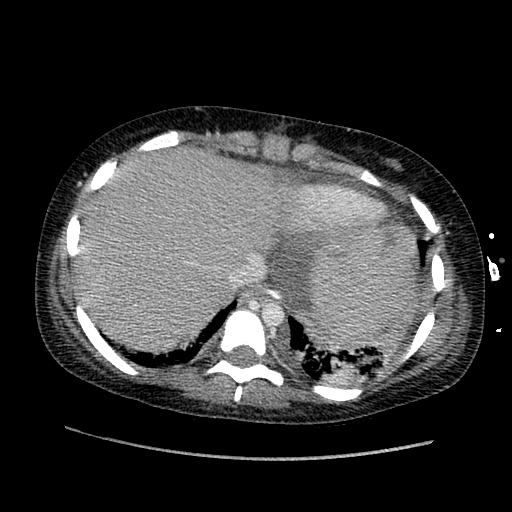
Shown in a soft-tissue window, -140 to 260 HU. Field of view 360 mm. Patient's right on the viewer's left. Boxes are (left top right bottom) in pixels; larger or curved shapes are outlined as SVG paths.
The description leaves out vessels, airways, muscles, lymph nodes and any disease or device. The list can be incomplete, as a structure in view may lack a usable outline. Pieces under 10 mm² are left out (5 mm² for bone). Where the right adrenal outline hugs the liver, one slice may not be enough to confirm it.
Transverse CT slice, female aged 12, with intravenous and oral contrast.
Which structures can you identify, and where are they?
Liver: outline M171 147L200 150L239 164L271 170L285 181L286 192L271 249L240 279L189 339L166 351L153 352L120 341L86 314L74 289V265L84 217L106 182L130 162Z; outline M381 226L385 229V240L379 254L365 271L357 275L328 277L316 282L312 281L313 259L321 241L326 238L356 234Z
Right lung: outline M194 346L197 348V350L189 359L167 365L155 367L146 366L138 363L134 359V357L140 352L156 355L167 354L177 350H185Z; outline M221 311L225 312V318L222 324L209 337L206 339H201L200 338L203 331L214 317Z
Spinal canal: outline M239 345L249 346L253 349L257 357L256 360L249 367L243 369L237 367L231 362L229 357L232 350Z
Esophagus: outline M266 284H272L280 288L283 292V298L281 300H278L262 295L259 292L258 288Z
Left lung: outline M291 319L301 324L308 339L317 350L332 355L329 371L322 373L317 378L310 376L305 371L302 365L304 354L301 351L293 349L290 345L289 321Z; (340 353 349 358); (361 362 376 373); (419 244 425 264)
Heart: outline M312 184L335 185L356 190L381 201L385 213L375 225L349 233L325 234L296 226L292 215L294 206L300 193Z
Spleen: outline M394 223L405 226L415 244L416 275L411 299L383 331L368 337L342 335L319 317L314 306L313 289L321 282L360 276L371 269L382 255Z
Left breast: outline M363 133L374 134L395 142L427 160L440 174L439 186L430 192H418L358 163L352 155L351 146L355 139Z
Bones: outline M73 216H76V219L80 226V231L75 253L74 255H71L66 247V232L68 224Z; outline M78 306L90 319V321L102 339L136 373L131 374L122 371L98 351L86 335L78 320L76 313V308Z; outline M107 162H115V169L113 174L101 186L96 189H91L89 185L94 175Z; outline M171 132H175L178 137V141L175 145H170L152 150L140 149L146 142Z; outline M222 360L226 361L233 366L240 368L261 364L269 370L278 373L282 378V383L278 385L265 377H255L248 381L238 382L226 373L218 371H208Z; outline M239 310H244L251 318L262 325L264 332L265 351L261 355L258 354L252 347L246 344L235 346L229 351H225L221 347L226 322L234 312Z; (234 386 242 400); outline M326 385L329 387H335L340 389H358L360 390V392L354 398L348 400H332L325 398L314 390L315 386Z; (361 171 379 185); outline M430 313L433 314L434 322L428 336L412 354L405 358L420 324L424 318Z; outline M412 197L422 203L431 214L435 224L438 226L436 232L431 231L424 223L413 206L411 200Z; outline M435 255L438 256L442 262L444 268L443 278L446 280L444 287L440 290H437L434 287L431 274L432 259Z
Skin surface: outline M184 106H225L354 128L396 142L435 167L465 205L489 268L481 339L463 376L439 393L363 419L326 425L287 426L212 419L159 409L105 391L63 368L42 339L34 302L38 244L52 195L78 155L103 134L141 116Z